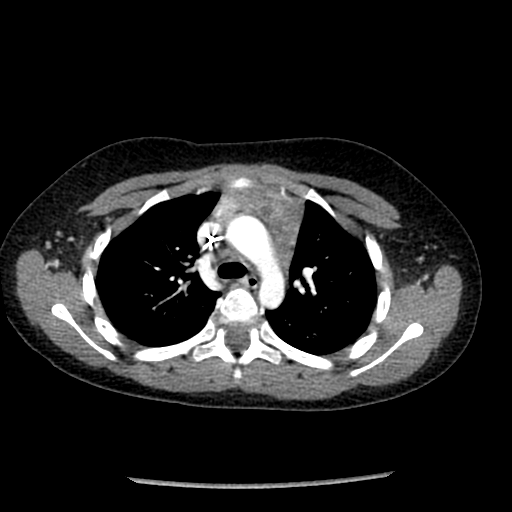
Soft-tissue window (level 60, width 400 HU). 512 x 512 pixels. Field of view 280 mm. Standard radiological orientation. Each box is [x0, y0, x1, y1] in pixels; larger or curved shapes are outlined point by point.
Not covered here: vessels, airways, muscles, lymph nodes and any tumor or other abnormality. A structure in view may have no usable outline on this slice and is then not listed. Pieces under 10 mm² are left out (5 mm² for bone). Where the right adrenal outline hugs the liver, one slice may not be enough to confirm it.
Pediatric CT, axial slice, boy aged 5, IV and oral contrast given.
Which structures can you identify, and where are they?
- Spinal canal: [225, 327, 249, 351]
- Right lung: outline 208,192 216,194 217,200 195,230 197,255 189,253 178,261 184,267 184,275 173,274 168,278 170,282 176,282 175,290 150,310 154,312 176,296 186,297 192,283 192,278 186,277 195,274 207,289 218,294 213,308 202,327 185,339 166,345 141,343 117,327 106,311 97,282 102,255 115,238 152,207 182,196 199,196; 35.8 cm²
- Left lung: outline 308,202 318,206 359,244 369,259 375,282 375,301 365,328 342,347 327,353 311,353 285,341 274,330 267,315 281,306 292,289 302,296 309,293 314,298 318,294 314,282 318,270 316,265 305,265 296,277 290,276; 28.4 cm²
- Thymus: outline 237,189 254,189 261,191 271,198 272,205 269,208 260,208 251,205 239,205 230,209 224,215 218,218 213,217 212,211 222,196 231,190; 3.1 cm²
- Esophagus: [240, 275, 258, 289]
- Bones: outline 57,303 62,304 66,308 79,328 97,346 110,352 114,358 110,359 106,357 90,345 71,324 54,315 51,309; [82, 269, 95, 304]; [88, 229, 110, 258]; outline 97,317 107,321 111,325 116,334 115,337 119,343 109,342 98,331 95,324 95,319; outline 210,319 214,325 214,333 212,337 201,341 200,344 207,344 213,341 216,338 218,330 222,330 224,332 224,345 230,351 232,361 224,361 218,355 211,355 197,361 194,357 194,346 188,349 185,353 179,353 163,360 144,360 137,357 138,353 143,350 174,346 193,338 201,332; outline 164,190 168,196 166,199 163,199 152,204 142,212 139,211 150,198; [220, 288, 257, 321]; [234, 179, 247, 186]; [234, 370, 240, 377]; outline 264,322 266,322 270,329 288,345 308,354 327,360 329,362 327,368 309,366 288,357 273,344 264,340 259,333 258,339 263,344 271,348 274,353 279,353 280,357 278,362 276,363 261,357 255,357 247,363 241,361 240,360 244,351 250,345 250,332 254,328 259,333; outline 310,190 317,194 328,205 333,214 319,203 305,197; outline 372,332 375,333 375,341 362,355 356,358 352,358 350,355 355,343 361,338 368,336; outline 412,323 418,323 423,328 422,332 418,336 410,338 401,343 380,362 361,371 356,375 351,374 352,371 368,365 384,354 394,345 402,336 406,328; [366, 237, 384, 271]; [376, 286, 390, 321]
- Skin surface: outline 146,136 196,142 331,137 365,144 397,161 456,216 477,254 481,271 481,302 475,328 461,355 440,376 400,397 349,409 313,412 206,408 155,401 90,385 52,365 24,342 8,317 1,299 1,237 34,198 79,160 114,142